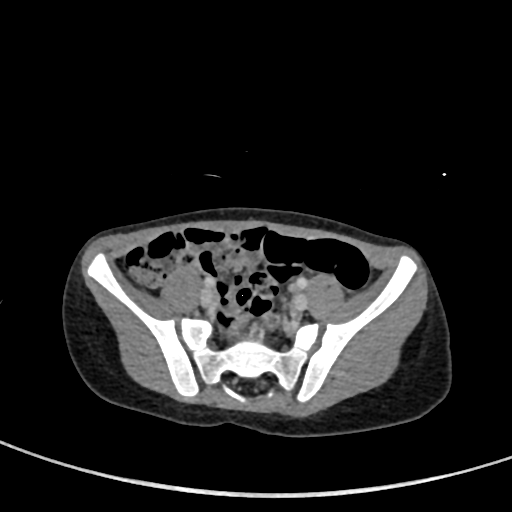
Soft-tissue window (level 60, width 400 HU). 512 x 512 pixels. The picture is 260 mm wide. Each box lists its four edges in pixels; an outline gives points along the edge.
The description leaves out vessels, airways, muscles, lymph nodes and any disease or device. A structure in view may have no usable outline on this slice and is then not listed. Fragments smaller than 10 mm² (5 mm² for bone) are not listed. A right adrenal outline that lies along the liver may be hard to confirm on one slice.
Transverse CT slice, female, 4 years old, with contrast.
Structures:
Large intestine at outline (174, 229) (181, 231) (189, 250) (195, 255) (195, 262) (176, 267) (164, 282) (155, 288) (148, 288) (134, 281) (123, 264) (125, 253) (166, 231); outline (268, 229) (293, 237) (333, 237) (350, 242) (367, 258) (370, 265) (369, 279) (357, 290) (344, 288) (329, 273) (318, 273) (310, 278) (299, 276) (293, 282) (282, 285) (266, 270) (262, 242); left=262, top=308, right=281, bottom=330. The small intestine is at outline (261, 225) (267, 226) (260, 243) (265, 272) (278, 285) (278, 295) (273, 306) (245, 334) (228, 333) (216, 316) (216, 279) (197, 269) (197, 255) (190, 249) (183, 230) (187, 227) with a hole (237, 265) (244, 265) (247, 270) (232, 274) (230, 269). Bones: outline (98, 254) (102, 254) (105, 258) (113, 277) (122, 291) (143, 312) (157, 320) (173, 320) (177, 338) (186, 353) (197, 385) (197, 392) (194, 395) (182, 395) (178, 391) (160, 345) (145, 323) (127, 305) (88, 274) (88, 268); outline (184, 318) (209, 323) (211, 331) (206, 338) (205, 346) (215, 353) (224, 352) (242, 342) (254, 342) (274, 352) (285, 354) (294, 347) (296, 334) (300, 328) (312, 324) (317, 324) (318, 327) (313, 343) (305, 351) (306, 357) (295, 381) (287, 389) (270, 370) (255, 376) (244, 376) (231, 369) (225, 369) (219, 374) (216, 382) (206, 383) (194, 357) (194, 351) (182, 335) (181, 321); left=225, top=388, right=243, bottom=401; outline (402, 256) (407, 256) (415, 264) (416, 269) (401, 293) (348, 340) (316, 392) (304, 401) (299, 400) (298, 395) (310, 358) (321, 347) (327, 325) (346, 323) (361, 314) (383, 291). The skin surface is at outline (231, 206) (312, 214) (395, 238) (413, 247) (429, 268) (449, 327) (452, 378) (442, 401) (418, 419) (392, 427) (329, 437) (293, 438) (228, 425) (179, 425) (116, 406) (95, 394) (70, 358) (62, 327) (64, 285) (78, 251) (92, 236) (109, 228).